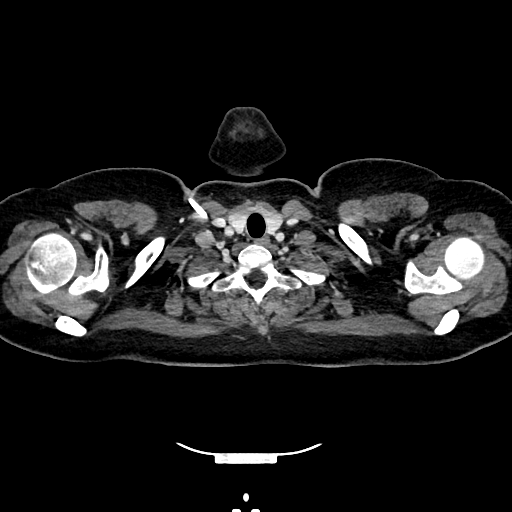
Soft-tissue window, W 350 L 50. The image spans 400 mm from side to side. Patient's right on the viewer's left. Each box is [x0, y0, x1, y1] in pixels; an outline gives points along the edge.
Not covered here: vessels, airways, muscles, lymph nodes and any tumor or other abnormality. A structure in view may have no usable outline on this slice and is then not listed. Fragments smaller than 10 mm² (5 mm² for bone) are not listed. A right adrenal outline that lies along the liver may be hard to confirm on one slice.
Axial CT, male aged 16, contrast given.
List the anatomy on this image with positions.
[{"structure": "spinal canal", "location": ["[247, 270, 264, 286]"]},
{"structure": "esophagus", "location": ["[253, 238, 269, 244]"]},
{"structure": "bones", "location": ["[24, 234, 75, 293]", "[56, 316, 85, 335]", "outline 100,248 105,253 107,258 107,286 102,291 93,288 78,294 71,294 69,288 74,281 79,276 87,277 94,271 96,253", "outline 156,238 163,239 163,246 161,251 149,267 132,284 127,287 126,284 136,268 136,257 148,244", "outline 213,272 217,272 217,275 210,282 202,287 193,286 188,281 192,277", "outline 254,245 263,247 269,252 271,257 267,261 253,267 250,267 247,264 246,265 249,269 241,275 247,286 254,290 260,289 268,279 267,273 262,268 270,263 283,277 290,276 299,280 295,289 286,289 278,285 274,286 262,296 260,301 257,302 254,297 241,286 231,287 228,289 218,288 216,283 217,281 230,276 242,265 238,258 240,253 248,246", "outline 293,270 301,270 304,272 311,272 322,275 324,279 319,283 309,284 297,276", "outline 340,224 345,224 350,227 363,240 366,245 367,254 370,259 369,263 360,257 342,239 339,232", "outline 410,262 415,266 420,273 428,277 432,276 437,271 438,268 441,267 451,278 457,281 461,285 461,287 458,290 447,293 438,294 429,291 419,291 413,293 406,287 405,283 406,270", "outline 452,309 457,310 458,313 458,318 455,325 452,329 445,333 436,333 435,329 444,315", "[445, 238, 483, 277]"]},
{"structure": "skin surface", "location": ["outline 242,106 260,111 283,143 282,155 268,170 271,176 312,184 329,168 343,162 388,158 422,166 445,178 480,182 508,196 511,199 511,336 442,363 359,364 349,367 280,362 184,367 129,359 84,363 40,355 1,340 1,199 30,188 54,186 81,174 106,168 162,170 190,186 213,180 222,171 213,162 210,147 225,115"]}]